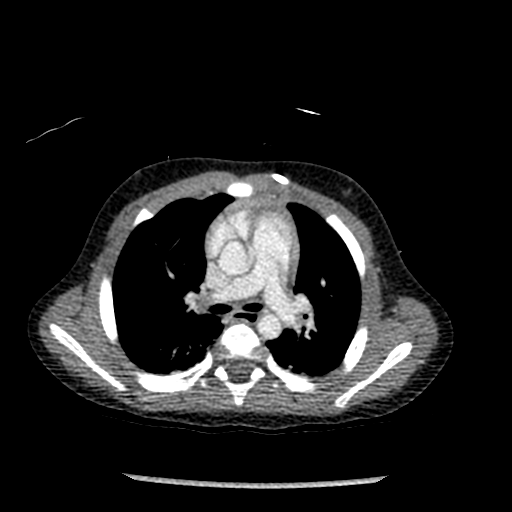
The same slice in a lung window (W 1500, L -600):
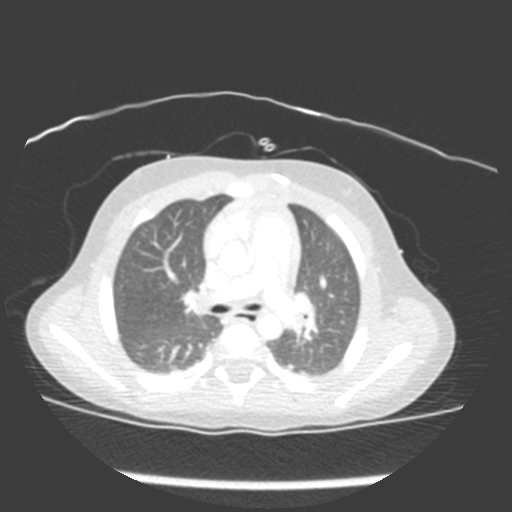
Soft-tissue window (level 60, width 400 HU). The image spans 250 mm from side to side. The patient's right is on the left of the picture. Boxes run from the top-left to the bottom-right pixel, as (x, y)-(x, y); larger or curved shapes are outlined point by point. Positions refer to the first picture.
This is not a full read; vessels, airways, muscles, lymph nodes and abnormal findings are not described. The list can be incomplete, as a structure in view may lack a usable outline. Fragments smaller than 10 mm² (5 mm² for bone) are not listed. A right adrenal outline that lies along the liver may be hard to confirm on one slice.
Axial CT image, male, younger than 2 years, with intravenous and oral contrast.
On this slice:
- Spinal canal: (227, 357)-(251, 382)
- Right lung: outline (217, 194) (225, 194) (230, 201) (207, 225) (203, 234) (203, 277) (181, 299) (186, 313) (200, 317) (210, 314) (216, 305) (226, 307) (225, 311) (215, 315) (221, 330) (206, 345) (201, 358) (191, 365) (182, 369) (173, 367) (168, 371) (145, 369) (127, 354) (116, 322) (113, 283) (122, 250) (139, 225) (169, 204) (184, 199) (204, 200)
- Left lung: outline (291, 203) (316, 212) (340, 237) (353, 260) (360, 283) (361, 304) (353, 336) (340, 363) (322, 375) (297, 373) (280, 365) (267, 346) (268, 341) (285, 329) (298, 332) (310, 323) (312, 316) (308, 298) (294, 291) (300, 244) (288, 209)
- Heart: outline (252, 207) (276, 210) (285, 215) (289, 223) (292, 239) (287, 268) (288, 297) (278, 309) (268, 307) (258, 295) (233, 301) (217, 299) (206, 282) (206, 248) (210, 238) (228, 215)
- Thymus: outline (246, 198) (263, 198) (273, 200) (283, 204) (288, 209) (295, 225) (299, 245) (299, 257) (296, 265) (292, 263) (292, 252) (294, 246) (294, 234) (292, 225) (286, 213) (281, 209) (263, 205) (245, 205) (237, 207) (228, 212) (220, 220) (211, 234) (206, 234) (209, 225) (226, 206) (232, 202)
- Esophagus: (228, 311)-(259, 324)
- Bones: outline (52, 324) (58, 326) (73, 338) (92, 361) (119, 382) (124, 389) (119, 389) (110, 383) (87, 365) (71, 349) (62, 343) (52, 332) (50, 327); (99, 279)-(116, 340); (135, 209)-(152, 224); outline (208, 353) (211, 355) (210, 366) (198, 377) (192, 385) (185, 390) (178, 390) (173, 392) (152, 391) (145, 388) (138, 380) (139, 376) (137, 373) (168, 376) (176, 373) (186, 372) (197, 364) (201, 363) (206, 358); (215, 367)-(227, 380); (221, 324)-(259, 357); outline (256, 368) (259, 368) (264, 374) (258, 378) (251, 387) (246, 390) (242, 402) (240, 404) (237, 404) (234, 401) (234, 395) (225, 383) (229, 382) (235, 385) (246, 384) (252, 380) (251, 375); (227, 183)-(252, 196); outline (269, 356) (280, 369) (295, 376) (304, 378) (309, 383) (313, 384) (313, 388) (311, 390) (305, 391) (291, 390) (286, 386) (285, 382) (269, 368) (267, 362); outline (331, 215) (335, 215) (355, 238) (364, 258) (363, 274) (360, 273) (354, 258) (342, 237) (327, 221) (327, 218); outline (404, 342) (409, 342) (411, 344) (409, 353) (406, 356) (387, 369) (378, 377) (376, 377) (356, 391) (346, 401) (343, 406) (336, 405) (336, 400) (339, 397) (357, 383) (367, 379) (384, 362) (389, 353) (396, 346); outline (362, 328) (366, 330) (367, 337) (364, 348) (358, 361) (349, 371) (347, 371) (344, 362) (347, 350) (357, 332)
- Skin surface: outline (183, 157) (307, 162) (336, 170) (357, 182) (381, 212) (407, 267) (440, 304) (451, 324) (449, 355) (430, 384) (409, 403) (386, 415) (339, 424) (271, 430) (201, 427) (138, 417) (90, 402) (58, 380) (31, 345) (28, 321) (32, 309) (75, 261) (98, 212) (113, 191) (146, 166)